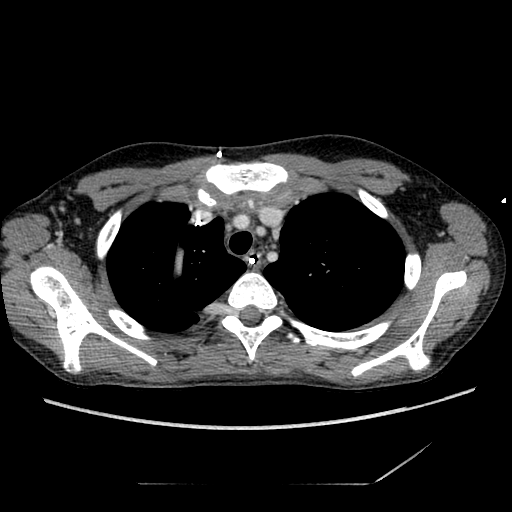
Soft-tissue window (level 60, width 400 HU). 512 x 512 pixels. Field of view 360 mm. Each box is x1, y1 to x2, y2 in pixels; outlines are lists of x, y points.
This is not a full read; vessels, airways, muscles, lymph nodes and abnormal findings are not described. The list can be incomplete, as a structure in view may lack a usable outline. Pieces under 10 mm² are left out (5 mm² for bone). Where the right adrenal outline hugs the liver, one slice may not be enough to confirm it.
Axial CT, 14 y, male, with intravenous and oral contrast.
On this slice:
- Spinal canal: x1=240 y1=305 x2=260 y2=324
- Right lung: outline [147, 204, 182, 204, 189, 213, 185, 222, 187, 228, 205, 226, 216, 218, 221, 219, 225, 252, 245, 265, 244, 271, 213, 300, 191, 310, 197, 320, 184, 329, 160, 331, 141, 323, 120, 304, 108, 276, 108, 253, 122, 225] with a hole [178, 239, 186, 254, 182, 279, 174, 286, 171, 268]
- Left lung: outline [321, 194, 341, 194, 358, 202, 388, 224, 403, 247, 403, 280, 393, 300, 372, 319, 336, 331, 303, 321, 264, 274, 265, 268, 280, 258, 280, 233, 290, 211]
- Esophagus: x1=243 y1=250 x2=263 y2=268
- Bones: outline [41, 267, 51, 267, 61, 273, 97, 323, 114, 337, 153, 358, 156, 361, 155, 364, 152, 365, 142, 357, 98, 333, 88, 332, 79, 345, 80, 368, 75, 370, 71, 363, 65, 367, 64, 348, 58, 333, 55, 310, 36, 294, 30, 280, 31, 274]; outline [117, 212, 120, 213, 119, 227, 107, 250, 100, 257, 98, 255, 98, 237, 106, 223]; outline [114, 309, 123, 312, 139, 324, 142, 328, 143, 334, 147, 338, 140, 339, 132, 337, 120, 329, 114, 323, 109, 315, 109, 311]; x1=198 y1=189 x2=215 y2=206; x1=206 y1=163 x2=287 y2=194; outline [228, 315, 234, 315, 247, 328, 254, 328, 260, 326, 267, 317, 272, 315, 276, 315, 281, 320, 281, 323, 279, 326, 270, 331, 262, 339, 256, 348, 254, 358, 250, 359, 248, 352, 241, 340, 233, 332, 223, 325, 222, 320]; x1=228 y1=273 x2=276 y2=309; outline [292, 321, 299, 322, 318, 330, 332, 333, 358, 332, 380, 323, 387, 323, 388, 325, 383, 333, 373, 341, 353, 349, 347, 349, 319, 344, 312, 345, 307, 343, 304, 335, 292, 323]; outline [458, 271, 463, 271, 465, 273, 465, 283, 460, 287, 448, 290, 441, 297, 437, 309, 425, 329, 422, 338, 422, 351, 429, 361, 423, 367, 414, 369, 410, 365, 409, 360, 404, 355, 400, 354, 372, 366, 357, 375, 352, 373, 352, 370, 361, 363, 377, 358, 409, 339, 423, 323, 431, 307, 435, 284, 438, 278, 444, 273]; outline [360, 190, 376, 199, 384, 207, 387, 215, 383, 217, 371, 210, 361, 200, 359, 193]; x1=405 y1=254 x2=421 y2=288
- Skin surface: outline [322, 134, 362, 138, 418, 164, 478, 207, 499, 232, 505, 252, 505, 276, 499, 297, 478, 331, 438, 375, 415, 385, 360, 392, 268, 384, 248, 389, 184, 388, 165, 391, 105, 385, 77, 387, 45, 371, 19, 346, 1, 296, 0, 282, 1, 222, 16, 207, 92, 160, 131, 144, 171, 142, 197, 146, 251, 146]